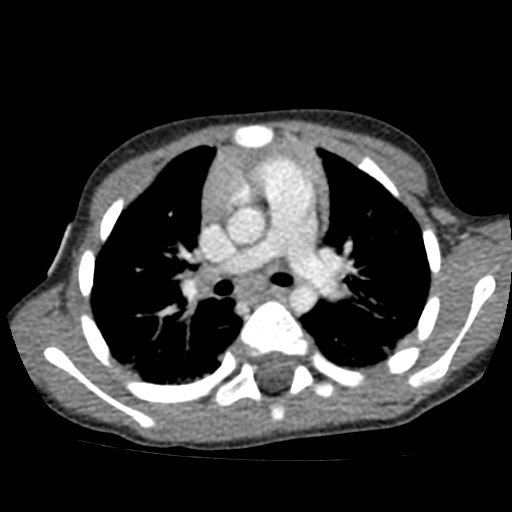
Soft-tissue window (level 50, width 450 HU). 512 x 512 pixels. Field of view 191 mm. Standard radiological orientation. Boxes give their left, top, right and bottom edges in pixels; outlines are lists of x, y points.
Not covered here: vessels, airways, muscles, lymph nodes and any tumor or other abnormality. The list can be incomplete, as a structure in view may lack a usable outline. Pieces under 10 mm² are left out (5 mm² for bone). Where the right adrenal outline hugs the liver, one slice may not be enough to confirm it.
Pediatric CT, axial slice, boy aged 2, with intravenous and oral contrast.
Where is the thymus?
Outline (287, 137) (300, 138) (312, 144) (327, 189) (328, 211) (325, 227) (321, 227) (318, 199) (308, 173) (295, 159) (280, 154) (261, 156) (241, 168) (231, 184) (224, 214) (214, 221) (204, 223) (203, 190) (217, 151) (222, 146) (259, 148); about 5.7 cm² on this slice.
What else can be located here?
Spinal canal: left=256, top=353, right=291, bottom=391
Right lung: outline (203, 146) (210, 148) (213, 154) (201, 185) (195, 243) (188, 248) (176, 238) (167, 247) (173, 251) (161, 252) (166, 258) (176, 258) (183, 266) (168, 279) (177, 286) (179, 297) (160, 309) (139, 311) (133, 315) (135, 318) (157, 319) (151, 337) (153, 341) (166, 326) (175, 329) (178, 337) (175, 356) (179, 364) (163, 375) (145, 375) (134, 354) (124, 358) (113, 352) (96, 320) (92, 306) (96, 261) (121, 215) (158, 181) (176, 158); outline (208, 300) (230, 304) (230, 315) (227, 321) (218, 324) (213, 330) (227, 330) (231, 326) (231, 323) (237, 320) (239, 322) (237, 331) (228, 343) (208, 354) (212, 357) (211, 361) (206, 362) (199, 358) (197, 360) (198, 368) (193, 366) (186, 367) (183, 364) (184, 359) (190, 353) (196, 351) (190, 344) (192, 325) (200, 305); about 23.0 cm² on this slice
Left lung: outline (322, 151) (341, 158) (380, 184) (410, 214) (421, 234) (429, 271) (421, 311) (411, 329) (381, 344) (376, 355) (351, 354) (332, 359) (320, 347) (318, 336) (302, 321) (322, 302) (330, 306) (347, 303) (359, 308) (365, 307) (363, 299) (376, 302) (357, 286) (354, 288) (357, 280) (367, 278) (360, 272) (362, 268) (352, 255) (352, 236) (348, 235) (340, 245) (326, 241) (331, 223) (331, 197); about 19.9 cm² on this slice
Heart: outline (266, 157) (287, 157) (295, 161) (313, 190) (316, 202) (315, 254) (322, 265) (322, 270) (313, 277) (299, 277) (283, 256) (246, 273) (227, 273) (208, 260) (200, 248) (202, 228) (219, 222) (228, 213) (232, 188) (240, 172); about 14.4 cm² on this slice
Esophagus: left=245, top=285, right=289, bottom=305
Skeleton: outline (49, 347) (55, 347) (60, 350) (86, 379) (106, 395) (124, 406) (136, 410) (147, 416) (152, 420) (153, 424) (146, 427) (141, 425) (131, 415) (111, 404) (69, 372) (49, 361) (44, 354) (44, 351); left=78, top=251, right=93, bottom=295; left=81, top=316, right=108, bottom=365; left=100, top=199, right=123, bottom=239; outline (227, 352) (229, 352) (235, 360) (233, 369) (205, 394) (196, 398) (177, 402) (153, 402) (138, 397) (128, 387) (128, 384) (131, 382) (170, 386) (192, 384) (213, 374) (221, 366); outline (245, 364) (249, 365) (252, 369) (253, 380) (260, 395) (259, 399) (246, 396) (241, 397) (227, 405) (221, 405) (216, 400) (216, 395) (219, 389) (239, 375); left=235, top=126, right=272, bottom=147; left=241, top=301, right=306, bottom=355; left=272, top=407, right=283, bottom=419; left=290, top=366, right=312, bottom=393; left=313, top=354, right=362, bottom=386; left=316, top=384, right=332, bottom=396; outline (365, 158) (371, 160) (389, 179) (395, 187) (397, 195) (394, 194) (374, 176) (359, 167) (359, 165); left=388, top=347, right=418, bottom=373; outline (487, 275) (490, 275) (493, 278) (495, 283) (494, 289) (489, 297) (480, 306) (469, 327) (460, 339) (445, 373) (436, 379) (425, 381) (417, 386) (413, 386) (409, 382) (410, 377) (436, 362) (458, 337) (466, 324) (471, 309) (474, 288) (476, 284); left=418, top=297, right=439, bottom=340; left=423, top=230, right=440, bottom=272
Outer skin contour: outline (297, 108) (350, 111) (397, 128) (423, 149) (445, 189) (459, 205) (473, 212) (510, 219) (511, 278) (507, 303) (510, 309) (478, 377) (443, 403) (393, 427) (235, 451) (139, 445) (88, 429) (58, 413) (41, 394) (22, 359) (12, 330) (12, 315) (18, 303) (48, 269) (96, 167) (123, 142) (160, 124) (203, 115)